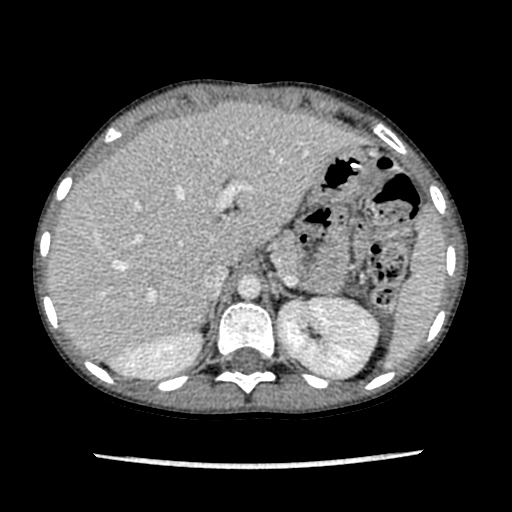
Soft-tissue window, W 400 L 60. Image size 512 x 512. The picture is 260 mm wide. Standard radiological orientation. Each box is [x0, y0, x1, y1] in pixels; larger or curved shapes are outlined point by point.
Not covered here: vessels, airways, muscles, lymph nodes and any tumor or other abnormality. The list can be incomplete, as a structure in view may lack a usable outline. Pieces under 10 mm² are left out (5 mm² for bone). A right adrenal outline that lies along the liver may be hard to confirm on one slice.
CT, axial slice, 9 y, girl, IV and oral contrast given.
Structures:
Vertebral canal: [229, 347, 262, 372]
Liver: outline 227,101 254,102 305,114 370,142 342,147 324,160 286,222 230,266 219,291 208,302 196,325 147,337 100,360 89,358 66,332 47,281 50,250 66,199 82,178 147,127 162,120 205,112
Spleen: outline 428,204 435,211 443,239 444,272 441,294 422,339 399,363 386,368 384,361 392,339 402,290 412,274 416,222 421,210
Stomach: [312, 147, 372, 203]
Pancreas: [267, 229, 299, 277]
Small bowel: outline 333,205 348,205 360,211 359,216 368,230 364,260 349,273 342,293 305,291 299,286 304,263 294,218 313,208
Large bowel: outline 374,150 387,152 400,163 414,180 421,200 411,225 412,239 405,271 389,312 373,305 370,298 373,284 366,267 373,238 366,198 375,176
Right adrenal: outline 216,299 218,299 218,301 213,308 213,329 210,337 207,339 207,334 210,328 210,322 208,321 202,326 201,324 207,316 212,302
Left adrenal: [268, 276, 298, 300]
Right kidney: outline 193,330 201,333 203,344 194,358 183,369 173,374 154,379 140,378 117,373 106,362 106,359 114,354 155,338
Left kidney: outline 320,296 351,300 379,324 377,340 367,363 346,379 323,377 304,366 285,348 277,332 277,314 285,303 295,299 309,301
Bone: [40, 232, 50, 256]; [44, 297, 57, 327]; [57, 178, 71, 199]; [85, 361, 112, 383]; [105, 128, 121, 141]; [158, 376, 187, 390]; outline 224,372 239,372 244,375 249,375 255,372 270,372 273,374 274,378 272,380 258,381 247,392 234,381 217,379; [218, 303, 273, 356]; [303, 374, 327, 388]; [366, 372, 393, 389]; outline 378,124 381,124 388,129 401,142 404,147 405,153 397,151 374,131 374,128; [428, 311, 444, 341]; [430, 186, 445, 213]; [446, 246, 455, 275]
Body surface (skin): outline 195,79 296,81 340,90 388,117 437,171 455,202 464,227 467,273 447,333 428,361 406,382 370,401 315,413 178,413 129,403 103,393 81,379 58,353 40,318 32,276 34,238 46,199 73,158 116,112 160,87